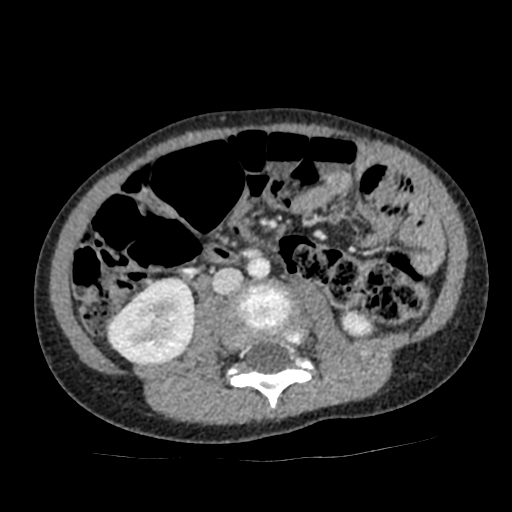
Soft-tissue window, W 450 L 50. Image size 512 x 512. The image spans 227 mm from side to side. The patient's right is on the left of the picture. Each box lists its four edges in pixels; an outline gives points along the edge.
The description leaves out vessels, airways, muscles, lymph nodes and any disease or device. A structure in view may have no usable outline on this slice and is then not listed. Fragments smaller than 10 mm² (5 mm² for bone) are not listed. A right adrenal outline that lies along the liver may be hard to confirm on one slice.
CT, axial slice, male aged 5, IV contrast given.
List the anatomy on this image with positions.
Small intestine: outline (136, 167) (138, 167) (139, 169) (139, 180) (143, 188) (149, 194) (172, 210) (176, 215) (152, 209) (135, 195) (122, 191) (118, 188) (118, 185) (121, 180); outline (207, 243) (220, 244) (230, 248) (237, 254) (240, 260) (234, 264) (220, 264) (204, 259) (203, 251); outline (249, 127) (350, 137) (402, 168) (422, 186) (439, 212) (447, 240) (445, 261) (429, 277) (412, 261) (401, 244) (388, 242) (362, 247) (361, 239) (373, 226) (358, 210) (353, 192) (305, 217) (270, 207) (263, 194) (272, 179) (271, 171) (250, 172) (228, 139) (230, 132); about 32.8 cm² on this slice
Large intestine: outline (114, 191) (134, 197) (154, 212) (177, 218) (199, 237) (202, 249) (189, 266) (175, 272) (153, 274) (120, 306) (101, 334) (95, 337) (85, 329) (76, 312) (69, 279) (70, 260) (82, 228) (103, 199); outline (217, 138) (229, 143) (249, 174) (265, 171) (270, 174) (269, 182) (246, 213) (247, 221) (256, 233) (267, 238) (286, 233) (301, 234) (322, 243) (339, 244) (351, 255) (365, 259) (404, 251) (431, 282) (432, 301) (428, 311) (412, 321) (387, 325) (379, 323) (358, 307) (334, 307) (315, 283) (285, 272) (271, 247) (250, 245) (225, 228) (202, 235) (144, 187) (140, 171) (149, 160) (174, 148); about 54.7 cm² on this slice
Right kidney: outline (166, 277) (182, 280) (191, 294) (194, 316) (191, 342) (179, 355) (165, 363) (134, 363) (112, 345) (107, 335) (108, 326) (141, 292); about 11.1 cm² on this slice
Left kidney: outline (349, 309) (354, 309) (361, 312) (370, 320) (374, 329) (371, 335) (359, 338) (349, 334) (343, 328) (341, 322) (342, 314); about 1.4 cm² on this slice
Skeleton: outline (300, 362) (308, 362) (310, 364) (309, 379) (303, 382) (294, 382) (286, 386) (280, 392) (274, 405) (272, 405) (266, 396) (258, 389) (251, 386) (238, 387) (233, 385) (231, 382) (233, 376) (240, 374) (251, 372) (261, 374) (275, 374) (287, 369) (296, 369) (299, 367); outline (257, 287) (272, 289) (279, 292) (287, 302) (284, 317) (274, 325) (262, 327) (256, 327) (252, 325) (249, 322) (248, 313) (242, 307) (242, 303) (248, 297) (251, 290); left=290, top=335, right=298, bottom=341
Outer skin contour: outline (268, 108) (318, 111) (384, 131) (426, 154) (453, 179) (473, 210) (487, 261) (485, 312) (470, 352) (442, 384) (407, 405) (366, 417) (322, 421) (252, 441) (226, 444) (170, 441) (135, 433) (101, 419) (80, 405) (61, 386) (46, 361) (38, 338) (34, 311) (35, 275) (40, 251) (52, 223) (90, 176) (153, 132) (201, 114)